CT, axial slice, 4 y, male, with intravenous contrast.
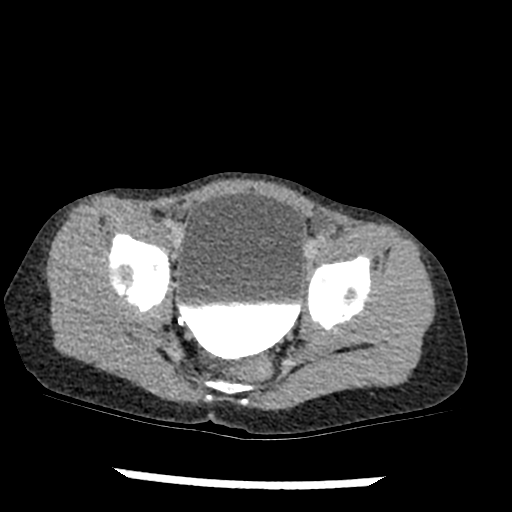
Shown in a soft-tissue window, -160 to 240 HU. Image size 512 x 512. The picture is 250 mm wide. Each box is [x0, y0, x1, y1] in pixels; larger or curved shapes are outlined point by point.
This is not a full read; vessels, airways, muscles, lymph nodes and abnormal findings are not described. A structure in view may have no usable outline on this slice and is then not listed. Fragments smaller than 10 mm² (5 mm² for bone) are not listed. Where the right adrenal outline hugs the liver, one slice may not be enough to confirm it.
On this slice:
| Label | Position |
|---|---|
| Urinary bladder | outline 230,192 256,192 283,200 299,212 305,226 304,288 295,321 269,347 237,358 220,357 204,349 190,331 176,302 177,262 185,238 186,219 204,199 |
| Rectum | [218, 352, 274, 383] |
| Skeleton | outline 117,234 126,234 137,241 155,246 167,257 169,270 167,289 161,301 145,311 140,311 136,305 130,303 125,293 120,295 112,283 111,277 116,273 120,282 127,289 133,281 133,270 128,264 121,264 115,271 110,267 109,255 113,239; [205, 396, 211, 400]; [206, 381, 251, 393]; outline 359,256 369,260 369,291 362,308 348,320 338,322 326,329 310,314 308,290 311,279 315,271 324,264 351,261 |
| Outer skin contour | outline 224,172 261,173 290,180 338,202 381,214 421,242 445,272 461,319 466,367 457,388 436,405 414,412 303,433 262,435 216,425 173,423 140,417 74,399 44,386 29,370 20,353 5,306 8,287 44,224 64,206 90,194 118,188 170,187 |